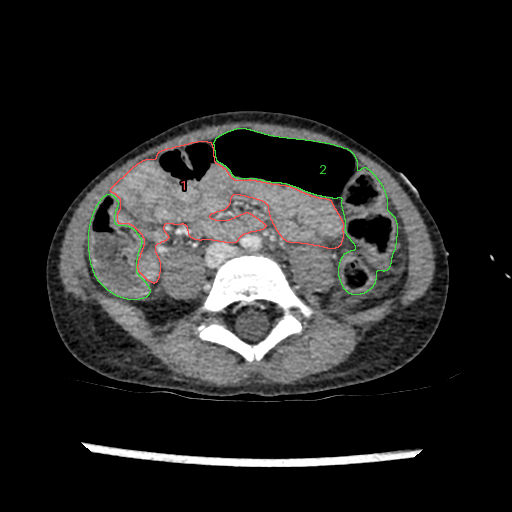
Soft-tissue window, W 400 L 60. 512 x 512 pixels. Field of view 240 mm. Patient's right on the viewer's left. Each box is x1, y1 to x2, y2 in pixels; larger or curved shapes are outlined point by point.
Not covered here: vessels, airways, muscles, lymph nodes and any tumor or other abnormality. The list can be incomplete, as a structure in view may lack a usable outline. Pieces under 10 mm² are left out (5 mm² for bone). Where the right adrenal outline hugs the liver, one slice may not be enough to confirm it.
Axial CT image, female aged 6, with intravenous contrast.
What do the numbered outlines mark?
1: small intestine
2: large intestine
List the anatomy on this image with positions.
Small intestine: outline [197, 141, 211, 142, 215, 162, 235, 180, 286, 185, 331, 200, 343, 222, 341, 244, 327, 248, 286, 241, 276, 230, 268, 206, 263, 201, 234, 194, 225, 209, 209, 216, 228, 220, 248, 212, 266, 225, 263, 229, 245, 233, 236, 242, 224, 242, 194, 239, 184, 224, 166, 223, 163, 228, 169, 237, 155, 246, 160, 261, 159, 277, 154, 283, 147, 280, 137, 268, 144, 239, 132, 225, 118, 223, 120, 199, 109, 190, 142, 160, 154, 159, 161, 150]
Large intestine: outline [106, 194, 113, 195, 118, 201, 114, 215, 115, 223, 133, 228, 141, 238, 136, 271, 150, 289, 146, 297, 127, 299, 117, 296, 97, 280, 92, 270, 88, 251, 89, 224, 96, 205]; outline [236, 128, 347, 148, 354, 154, 358, 170, 366, 167, 376, 176, 386, 194, 387, 209, 395, 217, 397, 236, 389, 268, 376, 272, 375, 283, 369, 290, 360, 294, 348, 293, 338, 276, 341, 257, 355, 248, 345, 232, 342, 199, 316, 195, 285, 183, 234, 177, 216, 160, 213, 142, 219, 135]
Skeleton: outline [287, 314, 299, 322, 301, 326, 300, 329, 281, 339, 261, 357, 251, 360, 225, 345, 204, 339, 200, 335, 200, 329, 202, 327, 214, 324, 223, 327, 249, 346, 255, 346, 262, 342]; outline [241, 256, 262, 256, 274, 262, 294, 295, 309, 312, 306, 314, 294, 305, 286, 309, 268, 299, 236, 300, 218, 310, 208, 309, 205, 303, 219, 269, 228, 261]
Outer skin contour: outline [232, 112, 282, 113, 324, 125, 386, 162, 403, 175, 419, 194, 445, 247, 448, 284, 443, 312, 435, 331, 421, 351, 406, 364, 380, 378, 328, 391, 211, 397, 110, 379, 84, 365, 67, 348, 52, 316, 46, 271, 52, 239, 70, 205, 102, 171, 140, 144, 184, 122]